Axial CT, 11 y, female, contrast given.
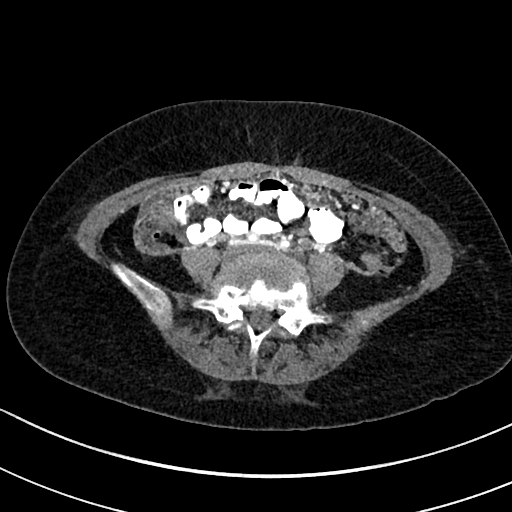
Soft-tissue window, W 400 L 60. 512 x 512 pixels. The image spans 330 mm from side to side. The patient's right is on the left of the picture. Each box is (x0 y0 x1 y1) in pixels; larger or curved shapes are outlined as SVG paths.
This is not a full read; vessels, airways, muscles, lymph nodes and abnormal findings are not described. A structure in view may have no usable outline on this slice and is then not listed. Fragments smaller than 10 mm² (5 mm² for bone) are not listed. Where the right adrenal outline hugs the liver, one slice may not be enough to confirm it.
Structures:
[{"structure": "large intestine", "location": ["(149 229 163 241)", "(361 253 381 270)"]},
{"structure": "small intestine", "location": ["outline M265 177L283 182L308 206L331 208L344 221L341 237L330 243H316L308 236L288 232L268 235L221 232L198 245L188 242L184 226L173 216L174 198L203 184L210 187L211 199L188 211L192 224L199 223L205 217L223 219L230 212L249 222L261 216L277 218L275 199L270 204L253 205L243 198L235 202L227 197L228 191L239 181Z"]},
{"structure": "bones", "location": ["outline M118 267L128 268L150 284L160 288L165 293L170 305L171 314V321L166 327H161L156 323L154 316L144 306L141 299L119 277L116 272V268Z", "outline M257 280L262 281L268 289L281 292H286L296 282H301L307 293V308L317 316H324L325 322L308 323L297 334H294L279 323L278 321L284 311L276 304L271 307L260 303L254 305L241 304L239 306L242 314L241 319L229 323L218 320L211 310L196 304L203 297L214 300L224 286H234L245 294Z", "(248 328 265 350)"]},
{"structure": "skin surface", "location": ["outline M200 100H295L362 110L408 128L443 153L478 192L510 245V365L452 397L386 421L333 430L246 431L189 423L140 411L66 383L37 364L18 341L6 303L10 263L35 207L55 180L106 134L154 110Z"]}]